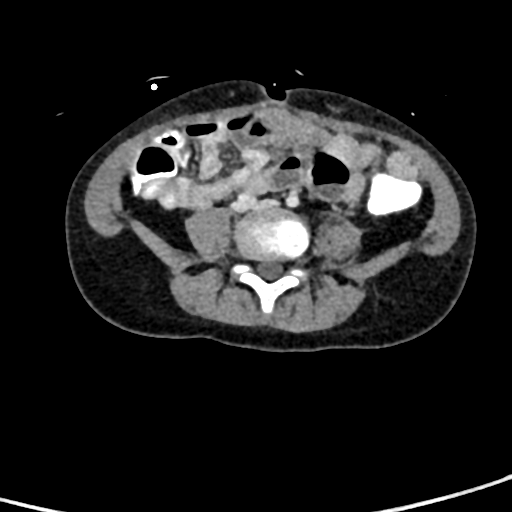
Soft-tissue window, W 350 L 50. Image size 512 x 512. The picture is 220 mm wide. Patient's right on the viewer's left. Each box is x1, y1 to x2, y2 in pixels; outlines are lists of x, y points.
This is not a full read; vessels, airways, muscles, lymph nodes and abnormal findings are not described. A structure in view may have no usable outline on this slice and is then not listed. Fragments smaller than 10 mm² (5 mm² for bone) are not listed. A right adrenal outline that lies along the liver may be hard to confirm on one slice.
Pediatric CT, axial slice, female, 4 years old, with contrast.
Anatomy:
| Organ or tissue | Where |
|---|---|
| Small intestine | outline [267, 105, 286, 108, 328, 131, 348, 134, 389, 152, 402, 149, 418, 164, 420, 178, 403, 178, 380, 166, 371, 167, 364, 173, 366, 185, 355, 203, 326, 201, 314, 196, 304, 186, 262, 194, 235, 192, 214, 200, 212, 207, 199, 211, 183, 206, 165, 208, 156, 199, 139, 198, 133, 194, 132, 160, 147, 142, 161, 132, 186, 123, 220, 120] with a hole [193, 138, 201, 144, 197, 171, 200, 180, 206, 180, 222, 169, 218, 146, 225, 139, 238, 147, 240, 160, 245, 166, 234, 169, 224, 179, 203, 185, 198, 185, 193, 179, 177, 177, 177, 165, 184, 168, 192, 153, 189, 141] |
| Large intestine | x1=367 y1=169 x2=422 y2=215 |
| Bones | outline [240, 265, 246, 266, 248, 268, 248, 272, 257, 276, 267, 284, 276, 282, 285, 276, 292, 276, 292, 272, 294, 270, 300, 271, 301, 275, 295, 276, 298, 280, 298, 283, 281, 292, 274, 299, 271, 310, 269, 312, 265, 312, 262, 308, 262, 303, 258, 293, 251, 285, 242, 281, 240, 279, 241, 274, 234, 270, 236, 266]; x1=261 y1=220 x2=307 y2=256 |
| Skin surface | outline [224, 80, 253, 82, 274, 97, 296, 88, 317, 88, 350, 96, 408, 124, 451, 163, 471, 197, 477, 230, 473, 258, 463, 288, 449, 312, 436, 325, 412, 339, 387, 347, 276, 353, 206, 339, 140, 335, 107, 321, 88, 304, 72, 274, 64, 229, 66, 202, 76, 175, 111, 136, 151, 108, 188, 90] |